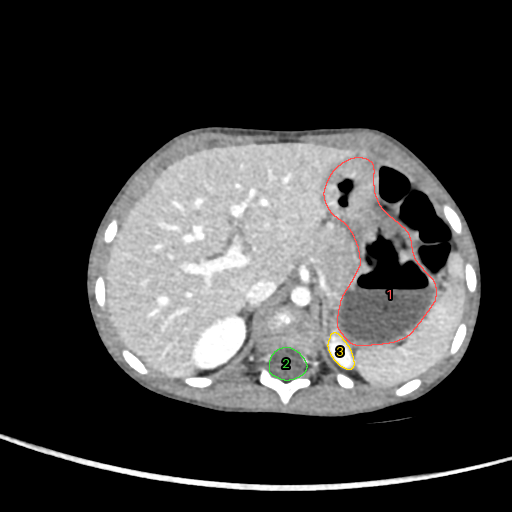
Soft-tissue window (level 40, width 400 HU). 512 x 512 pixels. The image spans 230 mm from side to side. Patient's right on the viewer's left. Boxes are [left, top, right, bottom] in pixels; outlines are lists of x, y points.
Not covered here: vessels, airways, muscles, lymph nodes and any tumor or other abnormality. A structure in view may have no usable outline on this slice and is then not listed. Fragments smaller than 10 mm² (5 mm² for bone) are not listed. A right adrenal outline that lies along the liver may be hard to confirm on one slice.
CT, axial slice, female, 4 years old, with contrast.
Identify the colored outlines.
1: stomach
2: spinal canal
3: left kidney
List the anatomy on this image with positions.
Spinal canal: [269, 347, 307, 380]
Liver: outline 270,143 321,145 357,152 338,161 326,175 321,187 325,216 282,280 258,279 247,290 246,302 241,309 219,316 204,327 189,353 194,368 189,375 174,377 160,373 146,365 122,342 110,320 105,282 118,231 143,192 179,158 214,147
Spleen: outline 455,252 461,256 463,263 465,297 461,321 447,351 425,371 411,379 390,386 372,384 358,370 356,353 373,347 400,346 412,336 450,286 449,261
Stomach: outline 354,157 372,162 374,192 379,204 408,232 415,259 436,287 435,301 421,321 409,335 394,342 355,345 337,327 340,300 360,259 352,233 330,212 323,192 332,171
Pancreas: outline 324,226 339,226 343,228 350,236 357,255 357,265 339,297 335,311 329,303 327,283 321,268 303,255 318,230
Large intestine: outline 382,159 414,179 430,196 451,227 453,242 446,267 440,275 432,275 418,260 410,232 382,205 375,183 376,163
Right adrenal gland: [242, 308, 253, 318]
Left adrenal gland: [321, 296, 334, 341]
Right kidney: [192, 316, 245, 369]
Left kidney: [327, 332, 354, 369]
Skeleton: [95, 277, 104, 305]; [104, 221, 117, 242]; [123, 350, 147, 373]; [186, 377, 211, 387]; outline 263,370 265,370 271,377 278,379 285,384 300,378 309,380 309,384 305,387 298,388 290,396 287,402 284,403 279,394 274,389 264,385 261,382 260,378; [278, 314, 290, 324]; [337, 374, 353, 388]; [396, 379, 420, 395]; [444, 206, 461, 232]; [451, 324, 466, 353]; [465, 264, 476, 291]
Outer skin contour: outline 207,127 263,130 366,128 394,138 426,166 459,210 473,240 479,264 480,298 473,332 462,357 445,378 413,400 370,413 333,417 285,413 230,414 156,393 134,380 118,365 98,334 88,300 88,261 94,237 113,199 145,160 176,136